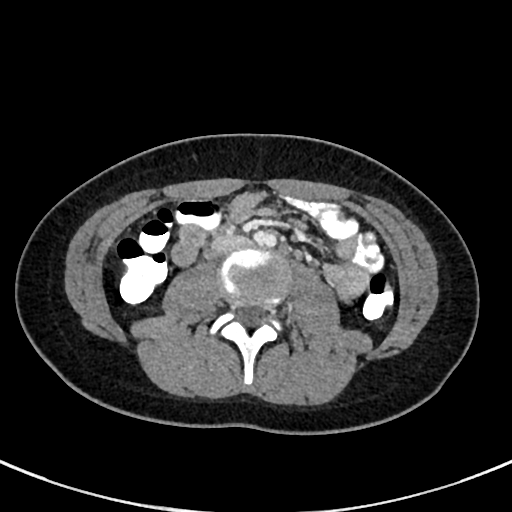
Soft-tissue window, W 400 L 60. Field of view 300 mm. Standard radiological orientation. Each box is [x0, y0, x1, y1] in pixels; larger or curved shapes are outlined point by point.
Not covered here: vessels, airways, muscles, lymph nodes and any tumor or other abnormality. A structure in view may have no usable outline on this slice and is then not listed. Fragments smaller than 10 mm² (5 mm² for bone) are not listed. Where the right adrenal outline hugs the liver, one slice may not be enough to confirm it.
Axial CT, 12 y, female, with contrast.
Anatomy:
The small intestine is at outline 249,190 256,190 264,195 260,203 262,206 278,208 289,213 305,223 307,231 278,217 255,215 238,227 208,240 188,266 178,267 172,262 170,247 177,239 175,205 178,201 192,198 228,198; outline 283,196 304,201 338,203 352,215 361,233 371,230 376,234 383,251 384,266 370,274 363,292 358,297 343,303 340,301 333,286 321,272 321,265 336,257 332,243 312,217 288,203; 30.4 cm². Large intestine at outline 163,205 168,206 174,216 174,227 168,247 167,278 143,303 125,303 118,294 110,271 108,251 121,234 134,231 144,217; [361, 271, 394, 324]; 20.1 cm². The bones are at [210, 313, 233, 333]; outline 240,250 259,251 264,253 267,252 269,257 264,261 264,263 259,263 253,267 244,267 235,263 232,264 227,273 229,280 234,285 234,290 230,292 225,287 225,283 221,272 222,267 224,262 233,252; outline 232,322 237,322 244,329 246,335 249,338 265,324 271,327 276,333 275,339 264,342 256,352 253,359 252,381 249,384 244,382 244,357 239,346 232,339 225,337 221,332 227,325. Skin surface at outline 236,133 306,136 356,150 413,184 456,228 471,255 477,275 477,324 459,364 440,389 423,404 379,425 325,435 287,435 244,427 165,425 123,415 87,399 63,381 34,349 19,320 14,289 20,257 41,219 72,190 130,156 185,138.